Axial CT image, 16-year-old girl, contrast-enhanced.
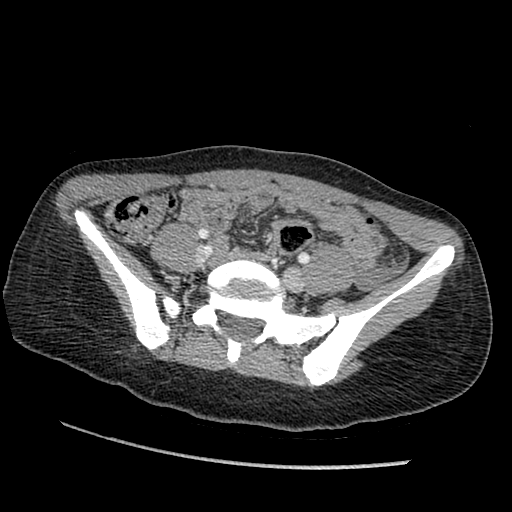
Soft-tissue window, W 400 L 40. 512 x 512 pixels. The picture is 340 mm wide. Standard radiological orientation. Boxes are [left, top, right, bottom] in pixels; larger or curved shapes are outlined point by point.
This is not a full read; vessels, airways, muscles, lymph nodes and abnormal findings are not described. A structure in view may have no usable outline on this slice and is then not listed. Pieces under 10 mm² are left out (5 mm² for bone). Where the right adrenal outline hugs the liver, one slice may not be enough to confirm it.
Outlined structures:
- Small intestine: outline 268,182 274,182 292,194 338,206 352,205 360,213 370,214 381,225 379,231 386,239 384,252 377,258 367,239 353,234 342,236 323,229 311,213 301,209 285,211 275,198 256,213 242,203 228,235 230,250 238,247 266,252 271,259 231,258 211,268 213,241 209,229 178,220 177,208 168,211 166,190 171,188 242,191
- Large intestine: outline 150,193 162,193 166,197 165,214 159,226 146,236 131,243 124,243 113,237 103,223 105,209 118,198; outline 288,218 306,220 310,222 315,232 316,238 310,246 306,246 296,253 285,255 276,251 273,247 272,224 277,220; outline 349,236 354,236 359,239 365,240 369,244 373,254 374,261 374,264 372,266 366,268 362,267 351,256 346,249 343,241 346,237
- Bones: outline 76,211 85,214 118,259 144,285 153,290 159,318 168,327 166,332 168,338 163,343 151,349 139,340 127,290 105,254 81,230 76,220; [163, 297, 179, 317]; outline 212,291 224,297 255,299 260,302 269,301 280,294 282,296 281,308 286,314 318,318 333,313 335,323 322,335 314,335 299,344 282,344 274,336 269,336 256,343 254,340 263,333 266,325 261,318 241,316 215,308 217,330 210,324 198,325 194,322 193,314 209,304; outline 237,260 251,262 252,261 268,269 278,279 278,290 269,287 264,282 258,279 253,278 243,279 239,277 233,277 220,289 209,283 210,275 218,266 223,266 228,262; outline 229,339 238,342 241,345 239,356 234,362 231,362 227,357; outline 447,245 452,246 454,250 450,264 440,272 427,277 392,298 363,325 342,358 336,374 322,384 311,383 302,368 304,357 326,339 338,324 339,317 366,310 379,303 411,280 441,246
- Skin surface: outline 223,145 331,158 453,215 464,226 476,248 491,306 489,352 483,369 471,386 454,399 414,415 361,423 345,429 295,433 253,425 214,423 150,405 119,387 97,381 31,351 16,339 1,289 14,247 28,217 43,191 58,175 72,166 95,160 159,156